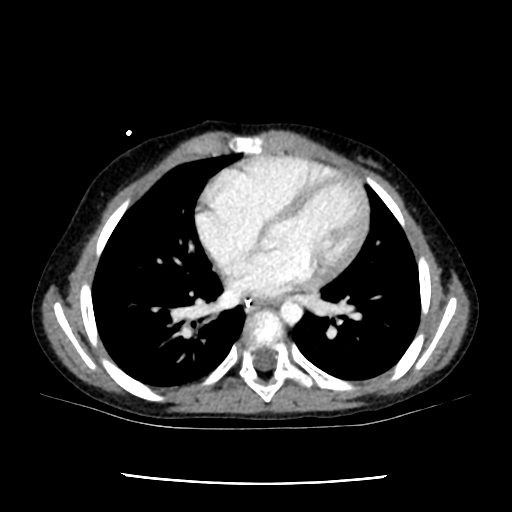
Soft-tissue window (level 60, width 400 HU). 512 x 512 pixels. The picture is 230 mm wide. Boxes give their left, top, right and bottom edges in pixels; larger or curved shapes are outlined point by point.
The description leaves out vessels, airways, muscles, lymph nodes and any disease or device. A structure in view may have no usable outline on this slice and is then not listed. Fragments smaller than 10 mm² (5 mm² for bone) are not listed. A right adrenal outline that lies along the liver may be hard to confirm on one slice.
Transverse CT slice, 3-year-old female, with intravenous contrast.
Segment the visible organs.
| Label | Position |
|---|---|
| Right lung | outline (223, 156) (233, 159) (205, 178) (193, 206) (192, 232) (177, 238) (177, 244) (185, 248) (186, 255) (182, 258) (173, 254) (169, 256) (182, 269) (188, 258) (194, 257) (199, 249) (217, 277) (221, 292) (208, 299) (190, 289) (187, 295) (191, 302) (186, 305) (170, 305) (165, 301) (147, 305) (151, 313) (165, 316) (163, 327) (169, 332) (151, 352) (181, 338) (187, 346) (174, 362) (179, 364) (190, 352) (193, 363) (196, 360) (196, 343) (205, 346) (208, 341) (200, 335) (201, 330) (222, 313) (238, 308) (243, 313) (241, 329) (224, 357) (206, 372) (164, 384) (144, 381) (127, 372) (114, 359) (98, 329) (92, 294) (100, 260) (120, 221) (167, 174) (180, 166); area 36.9 cm² |
| Heart | outline (262, 154) (301, 156) (337, 168) (357, 180) (367, 199) (367, 233) (358, 251) (334, 277) (298, 298) (231, 290) (210, 261) (196, 225) (196, 206) (209, 182) (230, 166); area 39.8 cm² |
| Esophagus | left=244, top=295, right=268, bottom=308 |
| Vertebral canal | left=255, top=351, right=274, bottom=370 |
| Left lung | outline (372, 196) (376, 196) (395, 219) (413, 257) (417, 270) (419, 315) (413, 335) (398, 358) (374, 375) (361, 375) (351, 372) (348, 367) (344, 372) (330, 366) (320, 367) (311, 361) (298, 346) (294, 329) (304, 319) (308, 324) (311, 317) (324, 318) (327, 326) (321, 332) (328, 342) (333, 342) (344, 325) (364, 320) (360, 302) (349, 293) (328, 299) (323, 290) (343, 274) (362, 251) (372, 231) with a hole (380, 292) (386, 297) (377, 302) (361, 299); area 21.8 cm² |
| Left nipple area | left=356, top=155, right=385, bottom=171 |
| Bone | outline (57, 302) (62, 309) (63, 314) (71, 329) (71, 332) (80, 347) (94, 364) (95, 367) (93, 369) (89, 367) (82, 359) (57, 320) (54, 311) (54, 305); left=80, top=285, right=96, bottom=345; outline (126, 201) (127, 206) (110, 233) (103, 248) (98, 254) (96, 251) (96, 245) (97, 239) (102, 228) (109, 217); outline (104, 360) (108, 361) (126, 375) (144, 385) (151, 392) (159, 396) (161, 399) (146, 399) (137, 396) (123, 388) (108, 373) (103, 364); outline (233, 346) (236, 347) (237, 354) (234, 363) (217, 380) (208, 384) (205, 383) (212, 373) (225, 360); left=236, top=138, right=261, bottom=154; outline (262, 311) (269, 311) (276, 317) (281, 330) (281, 338) (278, 341) (284, 345) (287, 358) (292, 366) (306, 376) (311, 377) (293, 358) (292, 346) (294, 345) (310, 363) (326, 374) (347, 383) (351, 388) (335, 390) (321, 387) (312, 377) (311, 384) (308, 386) (293, 377) (285, 377) (271, 398) (268, 401) (264, 400) (240, 374) (244, 352) (248, 351) (256, 373) (253, 381) (265, 387) (277, 381) (274, 372) (277, 365) (278, 351) (270, 344) (256, 344) (256, 336) (253, 333) (257, 327) (255, 315); outline (368, 178) (378, 184) (395, 202) (403, 217) (403, 224) (398, 220) (370, 185) (367, 180); outline (420, 335) (422, 335) (423, 341) (419, 353) (414, 362) (404, 374) (397, 379) (392, 379) (399, 361) (413, 341); outline (451, 298) (455, 298) (456, 300) (454, 313) (428, 358) (424, 364) (418, 369) (416, 368) (416, 364) (432, 342) (442, 320) (446, 307); left=419, top=258, right=430, bottom=313 |
| Body surface (skin) | outline (214, 120) (297, 123) (329, 130) (377, 150) (406, 175) (451, 238) (477, 297) (477, 322) (471, 341) (444, 378) (426, 391) (394, 406) (334, 419) (167, 420) (143, 417) (102, 404) (77, 389) (56, 369) (36, 337) (32, 303) (46, 263) (86, 190) (110, 162) (136, 144) |